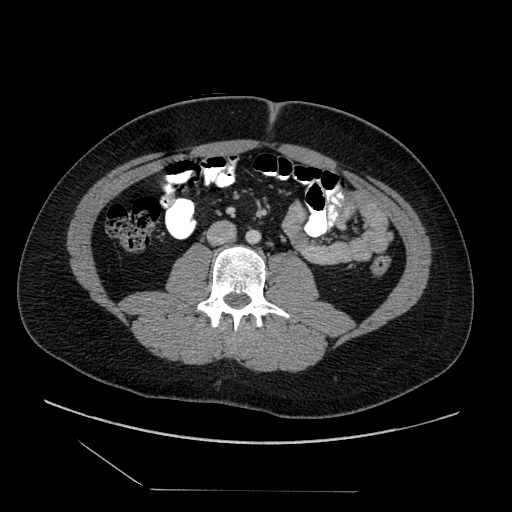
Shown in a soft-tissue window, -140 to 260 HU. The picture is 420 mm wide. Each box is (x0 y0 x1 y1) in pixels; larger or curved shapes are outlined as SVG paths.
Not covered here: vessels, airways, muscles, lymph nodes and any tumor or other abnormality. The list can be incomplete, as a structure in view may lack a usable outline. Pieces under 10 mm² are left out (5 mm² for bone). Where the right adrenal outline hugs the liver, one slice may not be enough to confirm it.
Pediatric CT, axial slice, 15-year-old boy, with intravenous and oral contrast.
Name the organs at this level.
Small intestine and large intestine.
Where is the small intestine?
Outline M233 154L241 156L235 168V183L228 187H218L213 184L207 186L199 180L195 186L189 188L185 194L196 202L193 213L196 221L195 227L185 239L179 240L173 237L166 227V208L162 201L160 181L162 169L180 160H198L207 156Z; outline M260 152L280 154L301 164L335 172L347 184L364 190L389 219V245L363 262L313 264L307 261L290 243L282 228L286 213L292 203L304 195L306 186L291 177L278 180L254 172L250 162Z.
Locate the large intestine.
Outline M142 195L156 196L162 206L163 216L154 230L149 246L143 252L131 255L103 233V211L112 202H121L128 205L135 198Z; outline M378 254H389L391 256V262L387 270L380 277H375L371 272V265L374 258Z.
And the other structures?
Bones: outline M234 247L251 250L262 259L265 271L262 295L268 303L281 309L288 317L268 312L260 316L261 325H258L256 317L249 313L240 318L234 329L233 316L230 313L223 311L218 324L213 326L211 318L198 308L201 302L210 297L216 258L224 250Z with a hole M235 289L246 293L251 298V301L241 309L231 308L223 301V296Z
Skin surface: outline M219 94L254 96L274 102H311L342 110L396 138L425 166L457 221L473 280V314L467 340L457 359L441 375L369 411L336 419L303 421L221 403L143 397L86 377L33 341L18 308V270L34 221L56 184L94 145L134 118L181 100Z